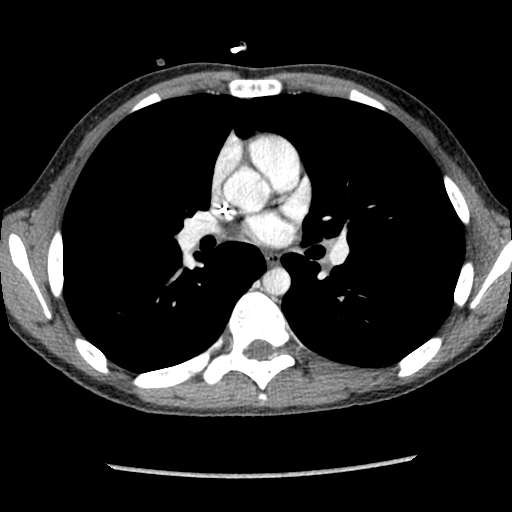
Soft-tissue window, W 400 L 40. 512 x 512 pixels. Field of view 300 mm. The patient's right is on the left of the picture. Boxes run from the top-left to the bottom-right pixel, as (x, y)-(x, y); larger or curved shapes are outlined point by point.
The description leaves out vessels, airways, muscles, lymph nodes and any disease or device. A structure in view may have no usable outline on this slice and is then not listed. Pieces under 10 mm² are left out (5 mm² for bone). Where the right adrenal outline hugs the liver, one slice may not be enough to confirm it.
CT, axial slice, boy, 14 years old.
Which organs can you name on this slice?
Spinal canal, right lung, left lung, heart and esophagus.
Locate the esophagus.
At (265, 251)-(279, 267).
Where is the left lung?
Outline (283, 94) (313, 94) (348, 100) (394, 118) (433, 161) (451, 207) (461, 223) (463, 260) (447, 314) (427, 339) (388, 365) (366, 367) (322, 355) (300, 339) (282, 308) (282, 300) (292, 285) (292, 277) (282, 263) (285, 254) (306, 258) (307, 250) (320, 246) (323, 254) (308, 259) (319, 267) (315, 278) (324, 280) (350, 253) (349, 217) (336, 235) (323, 235) (318, 241) (303, 244) (302, 224) (312, 205) (312, 181) (304, 160) (295, 145) (281, 133) (246, 129) (247, 102) (253, 98) with a hole (326, 213) (333, 217) (323, 222) (320, 218) with a hole (347, 287) (368, 297) (355, 298) (349, 294) (342, 303) (338, 319) (339, 302) (335, 297).
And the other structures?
- Spinal canal: (244, 339)-(273, 361)
- Right lung: outline (196, 94) (226, 95) (240, 101) (232, 126) (215, 157) (209, 206) (187, 215) (181, 228) (171, 235) (179, 247) (181, 264) (162, 286) (168, 287) (186, 269) (204, 266) (195, 254) (201, 251) (200, 242) (207, 236) (214, 239) (215, 248) (225, 242) (254, 246) (263, 257) (265, 269) (236, 300) (223, 329) (208, 347) (173, 365) (132, 371) (108, 358) (86, 337) (70, 313) (64, 297) (64, 214) (88, 160) (118, 124) (153, 104)
- Heart: outline (232, 131) (244, 140) (256, 135) (277, 135) (295, 149) (300, 159) (310, 185) (309, 204) (298, 237) (282, 248) (267, 248) (244, 239) (223, 225) (211, 210) (216, 159)
- Bones: outline (11, 234) (16, 235) (23, 244) (31, 274) (45, 302) (50, 314) (49, 317) (47, 317) (44, 313) (42, 305) (28, 279) (14, 264) (11, 258) (9, 249) (9, 237); (48, 234)-(63, 295); outline (77, 340) (82, 340) (91, 344) (102, 353) (105, 359) (106, 371) (102, 372) (97, 370) (84, 359) (76, 345); (134, 93)-(159, 109); outline (205, 354) (207, 354) (208, 356) (206, 364) (199, 371) (196, 372) (189, 369) (187, 371) (187, 378) (179, 383) (167, 387) (145, 388) (139, 386) (135, 382) (137, 378) (142, 374) (176, 366); outline (250, 292) (259, 292) (273, 302) (283, 318) (288, 337) (277, 346) (265, 339) (253, 339) (241, 353) (249, 360) (258, 361) (269, 361) (276, 356) (288, 355) (294, 362) (276, 373) (263, 388) (247, 374) (232, 369) (224, 373) (216, 382) (209, 383) (204, 378) (204, 373) (216, 358) (227, 356) (232, 352) (233, 334) (230, 320) (238, 302); (230, 79)-(280, 96); (259, 394)-(265, 399); (350, 90)-(383, 108); outline (432, 339) (438, 339) (440, 341) (440, 345) (431, 359) (413, 373) (401, 376) (399, 373) (402, 369) (402, 360) (413, 351); outline (446, 178) (448, 178) (456, 186) (465, 201) (469, 214) (467, 221) (464, 221) (458, 215) (448, 195) (445, 186); (454, 264)-(473, 304); outline (509, 242) (511, 247) (511, 256) (508, 268) (487, 287) (478, 303) (474, 307) (472, 307) (471, 303) (482, 288) (486, 278) (502, 250)
- Skin surface: outline (232, 61) (260, 67) (332, 64) (361, 70) (410, 93) (444, 122) (510, 214) (510, 299) (498, 331) (484, 347) (425, 385) (376, 403) (289, 415) (195, 417) (147, 413) (105, 399) (71, 380) (19, 338) (1, 299) (1, 215) (33, 184) (75, 124) (114, 90) (163, 65)